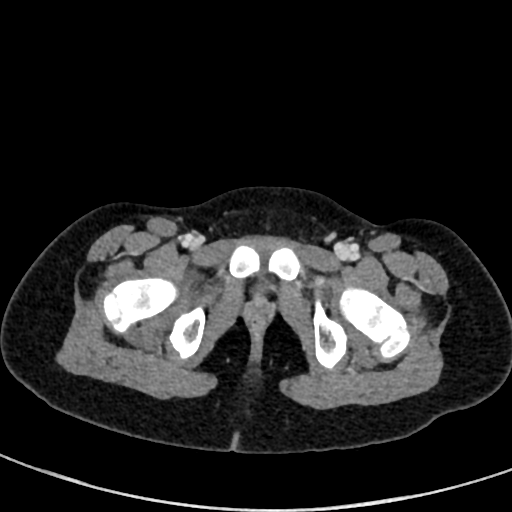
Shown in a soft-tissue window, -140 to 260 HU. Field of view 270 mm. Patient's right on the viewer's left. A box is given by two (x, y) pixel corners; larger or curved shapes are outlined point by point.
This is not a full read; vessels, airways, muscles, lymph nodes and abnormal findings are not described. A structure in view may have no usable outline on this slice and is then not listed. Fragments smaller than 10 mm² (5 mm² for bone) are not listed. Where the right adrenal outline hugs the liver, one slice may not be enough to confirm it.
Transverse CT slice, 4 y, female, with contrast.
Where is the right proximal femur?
Outline (150, 277) (160, 277) (173, 282) (179, 289) (179, 297) (173, 304) (157, 315) (135, 320) (126, 332) (119, 333) (115, 331) (104, 314) (104, 296) (120, 282); 8.0 cm².
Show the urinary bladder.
At (251, 281)-(268, 293).
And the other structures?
Rectum: (251, 317)-(264, 333)
Left proximal femur: outline (352, 288) (362, 288) (372, 292) (402, 316) (409, 331) (409, 339) (399, 354) (390, 358) (381, 356) (378, 353) (379, 343) (359, 331) (346, 319) (341, 308) (341, 298) (345, 292); 8.0 cm²
Other bones: outline (196, 308) (201, 308) (204, 315) (205, 320) (202, 336) (197, 349) (191, 355) (182, 358) (180, 356) (180, 353) (173, 346) (170, 340) (170, 335) (172, 333) (176, 320) (183, 314) (189, 313); outline (240, 246) (247, 246) (253, 249) (258, 255) (259, 268) (256, 271) (253, 271) (243, 277) (236, 277) (232, 275) (230, 272) (230, 260) (235, 250); outline (282, 248) (290, 249) (299, 263) (299, 270) (296, 276) (291, 280) (284, 279) (274, 271) (271, 271) (269, 269) (269, 261) (272, 254) (276, 250); outline (318, 301) (326, 317) (337, 323) (342, 328) (346, 336) (345, 352) (330, 368) (322, 365) (318, 361) (315, 353) (315, 334) (313, 320) (316, 312) (316, 303)
Skin surface: outline (251, 186) (307, 189) (375, 222) (422, 218) (452, 230) (480, 259) (510, 304) (510, 379) (481, 403) (447, 415) (396, 443) (355, 451) (259, 457) (162, 447) (84, 425) (49, 408) (1, 364) (1, 311) (33, 261) (79, 217) (115, 202) (185, 206)